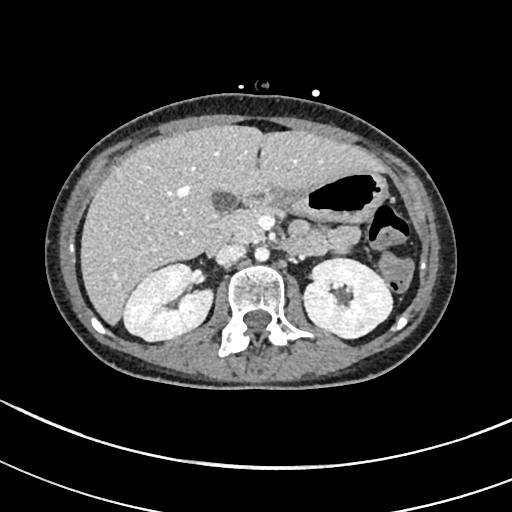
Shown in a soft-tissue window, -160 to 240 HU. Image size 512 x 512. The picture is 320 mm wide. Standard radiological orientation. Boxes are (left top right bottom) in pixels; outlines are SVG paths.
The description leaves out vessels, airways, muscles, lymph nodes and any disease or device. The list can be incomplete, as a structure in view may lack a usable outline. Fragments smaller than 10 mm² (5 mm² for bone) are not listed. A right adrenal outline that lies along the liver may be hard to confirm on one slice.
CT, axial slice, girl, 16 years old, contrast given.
Anatomy:
The liver is at outline M226 125L250 126L263 134L306 131L326 136L364 151L385 171L356 169L306 187L268 186L250 189L242 195L226 187L213 188L208 194V202L220 219L217 234L196 256L148 271L127 295L117 322L113 325L108 323L87 293L81 268L82 231L94 195L109 174L139 150L174 134Z. The right kidney is at outline M175 263L188 265L191 268V276L185 290L165 305L176 309L185 295L210 289L213 298L204 319L193 329L160 341H148L130 333L123 322V311L129 296L148 274Z. The duodenum is at outline M230 213L232 215L229 226V240L222 245L212 257L209 258L205 251L209 244L220 232L222 218Z; (242 188 269 207). Gallbladder: (210 189 239 215). Pancreas: outline M260 207L276 208L286 214L281 219L269 214H263L259 217L257 224L265 232V236L260 243L241 244L235 242L231 238V222L234 213L241 209Z. The spinal canal is at (244 310 269 330). Stomach at outline M360 171L379 174L385 181L386 187L381 199L359 223L319 222L267 203L268 195L274 189L313 188L344 174Z. Small intestine at (271 219 361 255). Left kidney at outline M336 258H349L370 268L384 282L392 298L389 314L373 329L352 339L316 325L308 316L304 304V292L314 281L313 268L321 262Z. The large intestine is at outline M382 203L391 205L399 215L407 220L410 226L409 237L405 241L389 248L397 257H410L414 262V271L409 286L401 294H395L389 288L377 266L381 253L372 249L366 240L368 221L376 208Z. Bones: (92 319 103 332); outline M253 266L270 268L281 277L283 315L295 328L308 332L310 335L288 339L283 344L273 343L267 328L272 316L259 307L251 309L242 317L246 326L244 334L248 338L247 345L240 351L221 356L219 351L222 346V333L232 317V308L228 299L232 279L240 270Z; (398 318 405 327). Skin surface at outline M222 92L285 96L348 112L402 146L437 187L455 236V281L445 310L433 330L392 369L365 381L316 389L184 387L141 379L111 367L76 336L62 316L46 276L44 242L52 208L74 167L97 142L133 118L180 100Z.